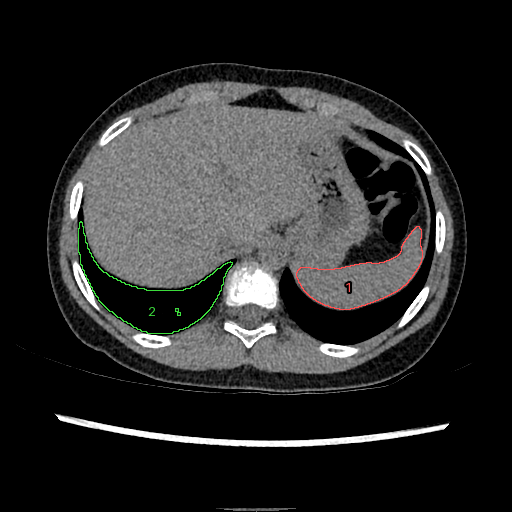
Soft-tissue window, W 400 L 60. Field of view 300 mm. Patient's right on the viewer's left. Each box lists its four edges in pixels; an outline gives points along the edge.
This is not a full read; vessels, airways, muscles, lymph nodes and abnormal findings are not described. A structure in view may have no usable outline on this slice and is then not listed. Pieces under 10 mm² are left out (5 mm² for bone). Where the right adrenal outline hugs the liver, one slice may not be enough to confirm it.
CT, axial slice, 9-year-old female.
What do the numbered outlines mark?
1: spleen
2: right lung
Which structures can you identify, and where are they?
[{"structure": "spinal canal", "location": ["left=239, top=304, right=263, bottom=327"]},
{"structure": "right lung", "location": ["outline (80, 221) (87, 247) (98, 266) (110, 276) (138, 288) (182, 290) (197, 284) (223, 264) (230, 261) (232, 264) (223, 278) (217, 298) (200, 319) (172, 333) (147, 333) (109, 311) (92, 290) (80, 264)"], "area": "19.7 cm²"},
{"structure": "left lung", "location": ["outline (431, 241) (431, 262) (423, 286) (390, 325) (366, 339) (354, 343) (323, 341) (296, 322) (282, 298) (280, 281) (284, 272) (288, 270) (299, 291) (308, 300) (326, 310) (355, 312) (379, 304) (410, 285) (422, 268)", "outline (372, 133) (378, 134) (390, 140) (394, 144) (401, 147) (406, 152) (407, 155) (404, 156) (395, 151) (387, 149) (372, 138)"], "area": "16.5 cm²"},
{"structure": "liver", "location": ["outline (210, 106) (309, 114) (332, 124) (340, 136) (336, 142) (308, 132) (294, 142) (291, 156) (305, 187) (302, 207) (294, 218) (269, 225) (255, 241) (226, 247) (207, 272) (190, 283) (171, 287) (146, 286) (119, 277) (96, 258) (86, 232) (85, 196) (94, 164) (103, 150) (130, 127) (181, 110)"], "area": "107.0 cm²"},
{"structure": "spleen", "location": ["outline (416, 226) (421, 229) (421, 262) (405, 285) (383, 298) (358, 307) (339, 309) (316, 301) (298, 282) (296, 272) (300, 267) (333, 269) (388, 260) (400, 252) (403, 242)"], "area": "16.5 cm²"},
{"structure": "stomach", "location": ["outline (307, 134) (326, 138) (335, 146) (367, 211) (365, 234) (347, 248) (342, 262) (334, 267) (301, 262) (286, 239) (286, 230) (300, 219) (308, 197) (306, 184) (293, 156) (294, 145)"], "area": "24.8 cm²"},
{"structure": "large intestine", "location": ["outline (355, 145) (366, 148) (384, 160) (404, 161) (415, 172) (416, 183) (412, 191) (419, 200) (419, 208) (411, 220) (407, 234) (397, 244) (387, 243) (382, 236) (380, 223) (369, 213) (366, 201) (346, 164) (344, 153)"], "area": "15.1 cm²"},
{"structure": "bones", "location": ["left=69, top=182, right=82, bottom=218", "outline (75, 262) (81, 269) (98, 308) (96, 308) (86, 298) (80, 289) (73, 271) (73, 265)", "outline (125, 118) (129, 119) (128, 125) (107, 143) (102, 145) (100, 143) (100, 140) (105, 132) (116, 122)", "left=134, top=334, right=170, bottom=348", "outline (226, 322) (233, 323) (247, 330) (255, 330) (265, 324) (269, 324) (275, 328) (275, 331) (273, 333) (263, 335) (257, 339) (250, 347) (247, 347) (238, 336) (224, 328) (224, 324)", "left=227, top=267, right=276, bottom=307", "left=320, top=344, right=357, bottom=357", "outline (426, 287) (428, 288) (428, 294) (424, 302) (416, 313) (401, 326) (399, 324) (407, 309) (420, 292)", "outline (405, 141) (408, 141) (416, 145) (423, 152) (429, 163) (429, 173) (427, 173) (422, 168) (407, 150) (404, 144)", "left=436, top=212, right=445, bottom=252"]},
{"structure": "skin surface", "location": ["outline (215, 62) (320, 72) (364, 86) (407, 111) (442, 154) (463, 204) (465, 266) (455, 303) (442, 330) (421, 358) (403, 373) (365, 389) (331, 393) (279, 395) (176, 385) (150, 379) (123, 367) (84, 343) (68, 325) (52, 289) (46, 249) (50, 202) (68, 155) (92, 123) (135, 86) (172, 70)"]}]